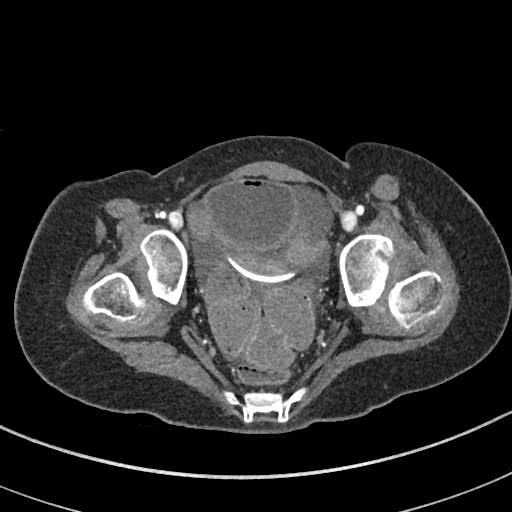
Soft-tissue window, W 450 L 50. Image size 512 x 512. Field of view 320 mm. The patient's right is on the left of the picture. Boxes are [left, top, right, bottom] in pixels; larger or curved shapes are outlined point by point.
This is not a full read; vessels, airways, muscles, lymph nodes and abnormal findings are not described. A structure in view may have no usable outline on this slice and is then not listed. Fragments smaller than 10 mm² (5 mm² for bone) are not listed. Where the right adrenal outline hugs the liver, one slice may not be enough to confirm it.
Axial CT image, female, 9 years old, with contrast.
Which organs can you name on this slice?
Head of the right femur, large bowel, bladder, rectum, uterus with cervix and head of the left femur.
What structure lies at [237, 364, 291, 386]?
Rectum.
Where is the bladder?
Outline 244,179 284,183 294,193 297,224 287,241 275,249 230,249 219,241 212,229 204,204 205,195 219,184; area 22.2 cm².
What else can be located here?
Head of the right femur: [83, 272, 146, 322]; area 8.7 cm²
Large bowel: [187, 208, 210, 242]; outline 217,262 239,272 248,282 249,294 258,302 263,300 269,288 289,284 300,277 306,277 315,284 311,292 314,339 288,366 267,368 247,359 233,361 221,350 213,334 205,302 205,283; [285, 236, 326, 268]; area 38.8 cm²
Uterus with cervix: [256, 259, 286, 275]; area 1.7 cm²
Head of the left femur: [387, 270, 445, 329]; area 9.7 cm²
Remaining bones: [140, 230, 187, 304]; [226, 392, 237, 403]; outline 302,389 304,391 301,397 298,400 293,401 289,405 287,411 287,419 285,421 278,420 278,412 275,410 265,412 255,411 252,414 252,419 250,421 246,421 244,419 243,408 247,404 245,397 247,394 278,394 281,397 281,402 283,403 287,401 297,391; outline 367,234 376,234 388,238 392,244 392,251 388,256 383,255 380,249 375,252 375,255 388,266 384,288 379,297 370,305 353,306 346,296 339,260 342,250 350,242
Body surface (skin): outline 259,135 301,138 335,154 363,142 388,144 418,154 448,174 482,210 510,258 510,323 489,353 467,371 436,387 405,395 354,419 318,423 277,437 213,433 170,425 147,415 103,411 67,397 46,382 27,360 18,341 14,299 32,236 55,197 82,180 128,170 162,170 208,146